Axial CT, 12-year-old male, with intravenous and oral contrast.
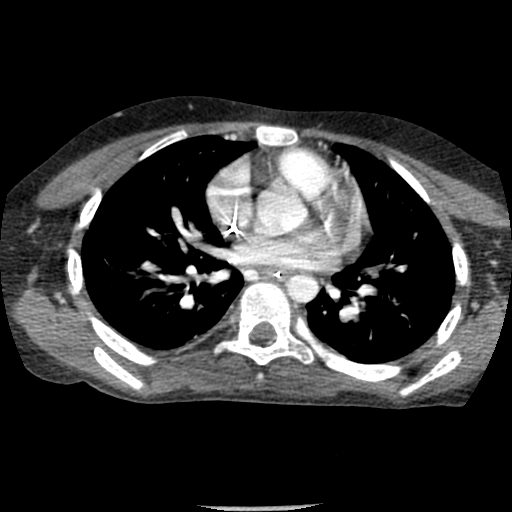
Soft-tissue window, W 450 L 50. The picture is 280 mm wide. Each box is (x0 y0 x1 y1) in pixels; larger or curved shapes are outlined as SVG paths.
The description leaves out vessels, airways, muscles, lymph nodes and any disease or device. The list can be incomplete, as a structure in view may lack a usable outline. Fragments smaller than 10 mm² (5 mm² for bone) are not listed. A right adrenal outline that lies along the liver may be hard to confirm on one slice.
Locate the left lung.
Outline M337 143L355 146L393 170L428 206L451 247L454 288L445 316L436 330L415 349L380 363L350 359L322 341L308 324L307 304L321 291L335 302L340 299L342 292L332 277L358 259L374 233L360 186L348 162L333 149Z with a hole M389 261L404 263L407 268L403 273L384 269L374 279L363 271L368 266Z with a hole M362 283L374 285L377 295L365 299V310L357 322H341L337 314L339 309Z; about 51.6 cm² on this slice.
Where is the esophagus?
At (272 269 282 279).
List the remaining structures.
- Spinal canal: (250 323 273 343)
- Right lung: outline M197 136H219L230 142L254 144L221 166L203 191L211 223L223 240L221 245L209 241L192 220H185L176 205L169 209L178 234L179 249L186 254L193 248L224 262L225 266L200 272L190 263L182 272L170 273L145 259L129 273L135 279L148 278L161 283L145 289L142 298L159 292L166 297L176 294L179 307L188 311L203 307L190 290L193 285L197 287L205 283L213 287L227 281L234 272L241 275L243 284L224 313L208 329L195 333L176 347H149L111 325L94 304L84 276L82 241L104 196L116 182L163 148Z with a hole M147 226L160 233L161 239L150 236L144 229Z; about 61.1 cm² on this slice
- Heart: outline M284 145H312L335 153L346 163L358 186L369 214L371 232L361 252L337 271L302 272L242 260L233 253L208 213L206 189L221 170L256 150Z; about 50.0 cm² on this slice
- Skeleton: (67 250 82 293); outline M96 189L99 191L101 195L99 203L91 219L85 225L77 227L80 223V215L82 210L90 199L95 195Z; outline M92 317L100 321L120 337L130 343L139 352L150 358L152 362L149 364L137 363L112 349L96 333L93 326L94 323L90 319Z; outline M96 347L102 349L119 366L140 381L142 385L139 388H135L103 367L96 360L94 355V349Z; outline M181 131H183L186 134L181 138L157 149L140 159L144 152L152 146L158 139L166 136H171Z; outline M257 283L273 284L281 290L287 300L290 312L289 332L301 342L295 343L288 338L287 350L292 351L296 348V352L301 356L300 359L293 355H280L264 364H259L248 355L226 347L218 351L215 350L223 342L234 341L238 338L241 300L245 291Z with a hole M265 320L274 327L277 334L276 341L265 348L250 345L248 333L257 323Z; (256 126 297 145); outline M298 318H300L303 321L309 337L313 343L323 351V356H321L314 349L312 344L298 332L296 328Z; (302 348 313 363); outline M330 355L342 357L350 362L357 364L395 366L398 368V370L396 374L382 380H362L330 367L327 364V362L330 359Z; outline M392 160L402 166L414 177L424 189L429 201H426L392 166Z; outline M452 351H456L460 357L459 362L452 369L444 374L430 379L406 394L400 393L403 389L418 383L445 356Z; outline M457 305L460 308V316L448 338L444 342L439 344V328L447 315Z; (452 244 467 284)
- Outer skin contour: outline M185 95L226 98L288 110H351L384 114L442 136L494 172L510 211V300L489 360L466 399L456 405L405 409L239 401L138 403L113 397L86 385L48 381L27 367L1 299V212L8 196L27 174L102 118L149 100Z